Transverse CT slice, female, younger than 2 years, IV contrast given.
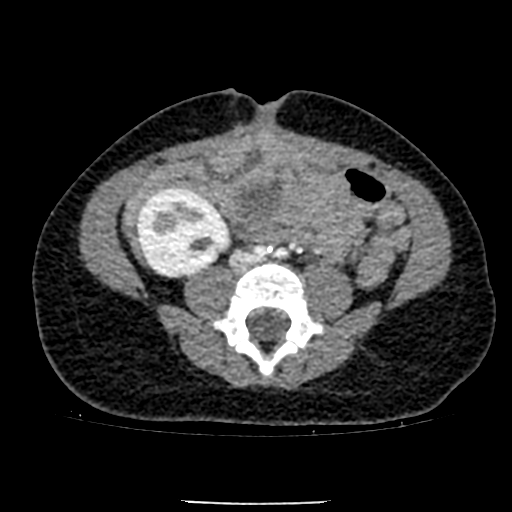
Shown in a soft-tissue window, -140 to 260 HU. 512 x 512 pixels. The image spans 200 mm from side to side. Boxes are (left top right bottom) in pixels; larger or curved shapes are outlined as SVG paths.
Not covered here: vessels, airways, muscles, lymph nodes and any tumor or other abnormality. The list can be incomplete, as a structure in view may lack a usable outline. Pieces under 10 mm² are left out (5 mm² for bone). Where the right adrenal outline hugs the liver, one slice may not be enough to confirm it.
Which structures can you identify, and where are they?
[{"structure": "small intestine", "location": ["outline M259 128L315 150L339 164L341 192L369 227L355 261L351 265L331 263L296 241L278 244L233 241L225 218L205 195L192 187L176 185L152 191L137 209L135 238L147 265V268L142 267L124 238L120 217L126 201L149 169L208 154Z with a hole M263 178L276 179L281 183L284 207L274 224L257 233L234 218L232 204L244 186Z"]},
{"structure": "large intestine", "location": ["outline M348 165L364 168L385 181L401 201L410 223L409 248L390 265L385 280L369 291L356 286L354 269L376 230V223L362 215L344 193L341 171Z"]},
{"structure": "right kidney", "location": ["outline M172 188H187L207 200L222 217L230 238L229 249L211 264L181 277L156 272L146 259L137 234L138 214L145 201L158 191Z"]},
{"structure": "urinary bladder", "location": ["(235 181 282 230)"]},
{"structure": "skeleton", "location": ["outline M265 264L283 266L298 274L300 295L307 313L321 328L303 346L284 355L268 374L261 371L253 358L231 345L226 335L216 326L227 315L232 301L238 296V285L243 275Z with a hole M264 304L279 307L291 320L285 343L268 360L248 339L245 324L248 313Z"]},
{"structure": "outer skin contour", "location": ["outline M215 91H234L257 98L311 91L347 101L380 118L406 137L460 193L483 242L494 297L495 321L484 357L439 405L414 417L360 426L248 427L149 423L115 417L89 406L58 377L42 347L32 290L36 248L48 216L75 179L128 130L172 104Z"]}]